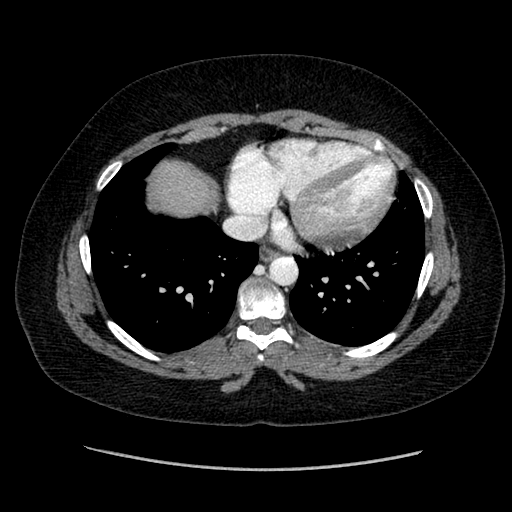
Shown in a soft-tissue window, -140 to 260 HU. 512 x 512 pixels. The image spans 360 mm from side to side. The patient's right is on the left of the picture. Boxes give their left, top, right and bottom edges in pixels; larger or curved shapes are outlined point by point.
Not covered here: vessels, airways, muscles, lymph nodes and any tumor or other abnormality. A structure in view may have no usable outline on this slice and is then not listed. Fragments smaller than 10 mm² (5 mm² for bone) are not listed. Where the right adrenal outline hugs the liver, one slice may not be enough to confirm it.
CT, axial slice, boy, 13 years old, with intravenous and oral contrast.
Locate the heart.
Outline (278, 136) (348, 140) (367, 146) (391, 160) (396, 171) (395, 190) (384, 215) (368, 234) (338, 251) (300, 254) (271, 245) (241, 226) (229, 207) (225, 193) (229, 165) (245, 144); about 80.9 cm² on this slice.
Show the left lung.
Outline (401, 174) (411, 183) (423, 216) (423, 260) (403, 314) (386, 333) (368, 343) (345, 345) (319, 337) (299, 323) (290, 307) (290, 294) (300, 276) (297, 261) (329, 256) (332, 260) (337, 254) (363, 242) (380, 225) (392, 205) (400, 201) with a hole (371, 259) (376, 265) (367, 268) (365, 265) with a hole (375, 269) (380, 273) (376, 278) (371, 275) with a hole (358, 273) (371, 288) (369, 291) (353, 278) with a hole (324, 274) (330, 278) (326, 284) (320, 279); about 59.3 cm² on this slice.
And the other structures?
Right lung: outline (164, 144) (171, 148) (140, 178) (143, 183) (141, 203) (145, 211) (154, 218) (179, 222) (206, 218) (228, 238) (257, 247) (257, 261) (237, 286) (233, 308) (224, 324) (202, 341) (176, 351) (160, 351) (145, 345) (114, 319) (96, 282) (90, 250) (90, 232) (102, 191) (124, 166) with a hole (210, 278) (214, 280) (214, 290) (209, 294) (207, 281) with a hole (159, 285) (163, 285) (168, 290) (164, 294) (159, 294) (157, 292) with a hole (177, 285) (184, 287) (182, 294) (174, 291) with a hole (186, 291) (194, 295) (193, 310) (183, 298); about 93.5 cm² on this slice
Liver: outline (167, 158) (192, 165) (216, 183) (219, 189) (219, 200) (208, 213) (181, 217) (150, 209) (146, 195) (148, 177) (153, 169); about 16.5 cm² on this slice
Spinal canal: outline (258, 318) (265, 318) (269, 321) (270, 328) (268, 331) (257, 332) (254, 330) (253, 322)
Esophagus: outline (260, 246) (265, 246) (273, 249) (277, 251) (279, 255) (269, 261) (262, 260) (260, 258); about 1.2 cm² on this slice
Skeleton: outline (84, 236) (87, 238) (89, 248) (89, 272) (84, 267) (79, 249) (80, 240); outline (116, 162) (120, 163) (119, 168) (112, 177) (99, 190) (97, 190) (96, 187) (102, 174) (109, 166); outline (108, 322) (112, 322) (117, 325) (145, 350) (157, 357) (158, 359) (150, 359) (128, 347) (117, 338) (110, 329); outline (242, 325) (246, 326) (257, 335) (267, 335) (278, 328) (282, 328) (291, 338) (291, 342) (283, 339) (277, 339) (269, 343) (263, 349) (260, 349) (253, 342) (247, 339) (240, 339) (237, 336) (236, 334) (238, 328); outline (252, 292) (255, 294) (255, 297) (258, 300) (260, 300) (266, 292) (271, 293) (275, 296) (279, 293) (283, 299) (284, 308) (281, 317) (270, 318) (264, 315) (260, 315) (250, 319) (242, 318) (240, 315) (242, 309) (240, 304) (240, 297) (242, 295) (246, 298); outline (392, 333) (395, 334) (393, 340) (382, 350) (371, 356) (362, 358) (352, 357) (347, 354) (347, 352) (353, 349) (371, 344) (384, 336); left=374, top=140, right=382, bottom=149; outline (415, 176) (420, 177) (421, 182) (427, 188) (432, 199) (431, 213) (428, 217) (424, 213) (422, 204) (418, 196) (418, 192) (414, 183); outline (428, 254) (431, 254) (433, 257) (433, 266) (427, 283) (421, 294) (418, 296) (418, 283) (420, 273)
Outer skin contour: outline (242, 54) (316, 56) (352, 64) (380, 76) (421, 109) (479, 179) (499, 225) (505, 289) (491, 351) (476, 375) (456, 390) (384, 419) (303, 429) (269, 425) (226, 429) (162, 423) (122, 415) (70, 395) (41, 368) (18, 318) (14, 286) (24, 224) (46, 178) (90, 118) (128, 84) (186, 62)